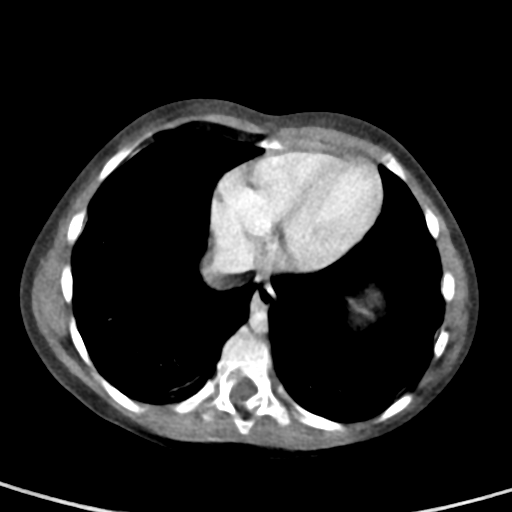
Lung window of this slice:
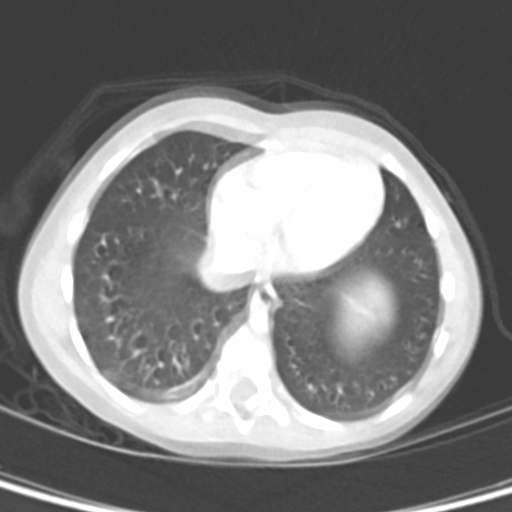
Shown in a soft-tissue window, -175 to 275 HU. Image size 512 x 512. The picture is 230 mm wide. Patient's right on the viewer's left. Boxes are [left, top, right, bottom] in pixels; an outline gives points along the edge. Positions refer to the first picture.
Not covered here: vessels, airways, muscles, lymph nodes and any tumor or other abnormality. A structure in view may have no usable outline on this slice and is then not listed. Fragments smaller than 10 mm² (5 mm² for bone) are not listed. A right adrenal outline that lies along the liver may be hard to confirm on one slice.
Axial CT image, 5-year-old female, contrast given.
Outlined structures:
The right lung is at outline 184,128 246,142 260,150 258,154 227,168 215,182 208,202 205,247 196,264 202,282 211,290 224,292 247,284 253,289 247,303 246,319 223,340 213,371 202,385 185,396 179,393 193,386 202,377 199,374 173,387 169,391 171,401 152,403 122,392 94,364 74,314 72,255 88,221 90,204 104,183 158,137. Heart at outline 306,151 359,158 376,168 381,200 370,227 335,261 311,271 261,269 232,263 221,256 212,235 211,210 214,193 222,177 252,160. Esophagus: [254, 284, 275, 307]. Left lung: outline 383,167 407,187 421,211 437,251 443,310 431,339 431,355 418,379 399,389 379,412 364,419 337,421 302,406 288,392 276,371 270,313 280,305 280,300 273,281 283,276 314,276 339,262 364,240 382,212 384,184 380,170 with a hole 368,277 376,278 387,289 391,303 390,319 373,333 354,341 346,336 341,326 340,294. The skeleton is at [61, 268, 71, 300]; [68, 213, 83, 240]; [70, 322, 87, 361]; outline 125,150 127,150 128,153 104,177 101,177 100,175 106,164 117,154; outline 102,382 106,382 124,395 140,409 138,411 133,411 117,402 109,394; [176, 382, 213, 412]; outline 236,337 246,341 251,339 266,348 268,357 266,374 270,390 285,411 288,419 286,423 279,422 269,414 259,415 256,412 258,409 256,405 251,408 247,406 247,401 258,392 258,388 254,381 238,367 227,376 228,380 233,380 228,398 234,413 219,409 215,405 214,401 220,392 217,380 220,371 218,365 224,356 226,345; [235, 418, 251, 433]; [262, 142, 280, 148]; [277, 386, 284, 394]; outline 292,402 311,414 324,418 339,425 340,428 327,430 314,427 303,422 294,415 295,410 292,406; [382, 155, 403, 176]; [383, 396, 409, 417]; [426, 210, 439, 236]; [435, 332, 447, 354]; [442, 274, 453, 299]. The outer skin contour is at outline 196,98 226,100 273,114 335,112 366,121 394,138 414,158 453,215 469,249 477,277 479,311 473,341 461,366 439,395 418,415 383,438 336,453 287,460 183,453 144,439 95,413 51,374 35,351 22,320 20,282 28,252 52,209 86,164 124,127 155,108.